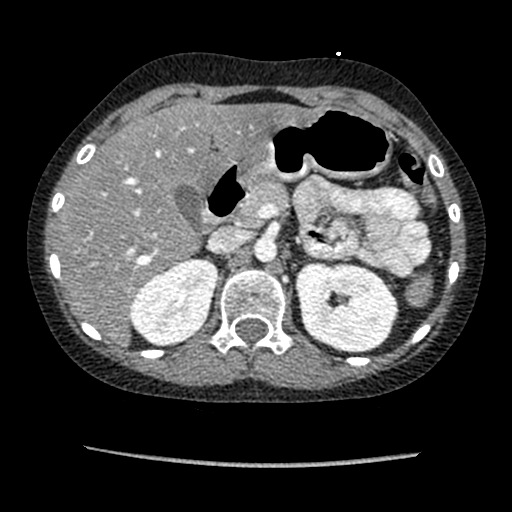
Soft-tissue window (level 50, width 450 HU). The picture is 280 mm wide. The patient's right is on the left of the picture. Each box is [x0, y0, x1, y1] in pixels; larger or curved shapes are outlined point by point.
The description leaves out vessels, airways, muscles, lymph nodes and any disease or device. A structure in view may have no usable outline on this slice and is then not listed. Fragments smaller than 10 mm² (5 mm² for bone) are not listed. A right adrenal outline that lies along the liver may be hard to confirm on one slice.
Axial CT, 10 y, boy, IV contrast given.
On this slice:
Liver: outline 186,102 285,103 307,111 270,128 225,165 204,189 186,179 171,186 172,206 185,225 197,235 200,246 194,253 153,273 133,291 127,306 129,341 126,346 119,346 87,323 72,304 53,244 54,221 64,206 71,180 107,138 151,112
Right kidney: outline 187,259 204,259 213,263 217,269 207,315 201,326 186,339 170,345 151,343 141,336 132,323 132,300 153,277
Gallbladder: [171, 182, 208, 234]
Duodenum: outline 256,148 260,149 263,158 264,177 229,216 220,223 212,223 207,217 205,207 211,185 226,167
Pancreas: outline 265,179 271,179 279,182 285,188 289,199 289,205 286,211 284,213 280,213 278,206 273,202 263,203 258,205 255,209 255,217 258,220 255,224 249,227 243,227 239,225 234,219 234,214 258,185
Spinal canal: [236, 318, 266, 340]
Stomach: outline 329,109 355,112 386,130 391,138 392,151 383,169 358,180 339,179 313,169 294,181 282,181 272,176 265,161 265,143 269,134 285,124 305,124
Small intestine: outline 311,175 321,176 345,188 394,187 412,195 419,204 420,216 427,224 431,242 427,257 407,276 401,277 356,258 321,259 308,254 300,241 293,195 298,185
Left kidney: outline 310,263 364,267 385,283 395,301 396,313 389,334 380,344 367,351 347,351 316,339 306,330 295,281 299,271
Large intestine: outline 400,148 407,148 412,151 423,166 433,186 437,198 436,206 433,211 426,206 415,194 404,186 397,168 396,161 396,152; [405, 269, 433, 307]
Bones: [49, 254, 60, 277]; [52, 193, 64, 211]; [76, 144, 94, 163]; [82, 322, 100, 339]; [141, 350, 163, 359]; outline 249,270 265,272 271,276 278,282 285,297 281,330 291,339 291,343 281,353 275,353 268,346 257,345 269,331 268,325 258,317 240,319 234,325 235,333 244,343 242,345 232,345 223,353 210,341 222,325 220,302 224,288 242,272; [347, 357, 368, 366]; [412, 324, 429, 342]; [428, 154, 443, 176]; [448, 204, 459, 222]; [448, 262, 458, 282]
Skin surface: outline 186,52 209,52 255,60 355,60 375,66 398,79 426,109 460,157 475,185 485,223 485,256 477,297 463,329 446,353 422,376 389,393 361,399 303,403 203,403 117,389 84,371 60,347 42,315 28,272 28,218 37,184 65,138 120,81 152,60